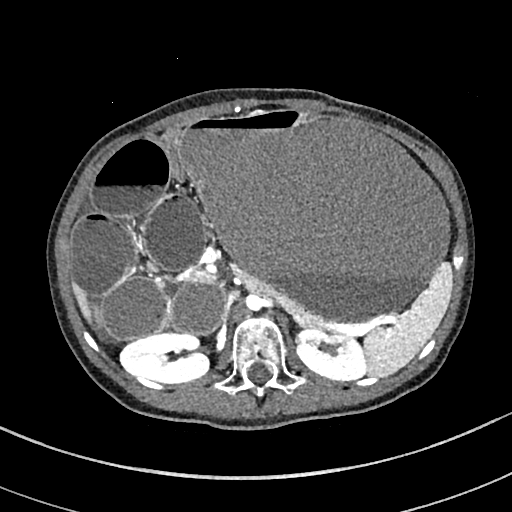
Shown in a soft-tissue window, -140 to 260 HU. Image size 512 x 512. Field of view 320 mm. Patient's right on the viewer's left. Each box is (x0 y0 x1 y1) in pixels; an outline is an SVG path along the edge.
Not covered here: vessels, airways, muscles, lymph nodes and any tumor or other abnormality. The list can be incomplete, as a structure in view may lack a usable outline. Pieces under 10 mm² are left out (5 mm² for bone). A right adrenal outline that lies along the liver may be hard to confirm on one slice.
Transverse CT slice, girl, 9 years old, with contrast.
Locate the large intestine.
Outline M179 125H183L184 128L177 136L176 154L177 159L185 173V179L183 181H178L172 176L170 159L165 150L157 142L146 138V134L149 131H155Z.
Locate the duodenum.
At (170 282 225 333); (188 109 299 130).
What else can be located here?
- Spinal canal: (248 363 270 383)
- Liver: outline M73 284H75L79 288L85 297L89 309V319L82 313L80 309L72 288Z
- Spleen: outline M444 262L451 266L452 289L447 309L434 333L396 372L386 376H369L364 339L376 328H390L408 311L429 286L434 273Z
- Stomach: outline M314 115L349 120L388 137L432 179L443 196L449 225L447 250L427 283L397 312L386 311L366 321H336L301 305L247 271L221 244L181 161L179 139L187 130L280 132L291 130L300 119Z
- Pancreas: (184 269 215 283); outline M231 263L236 264L244 273L252 278L273 288L294 304L322 317L325 325L335 333L331 334L314 327H302L281 304L250 291L233 272L230 266Z
- Small intestine: outline M136 139L148 140L164 152L168 164L166 193L182 194L195 203L203 228L204 250L199 261L189 268L165 269L146 252L143 237L146 215L121 217L119 221L138 245L136 273L154 281L165 294L166 323L158 331L140 337L104 343L92 327L88 298L71 274V230L90 212L88 192L100 167L121 145Z
- Right kidney: outline M162 333L189 334L195 336L200 342L198 347L193 350L177 348L162 352L158 356L160 363L165 364L190 354L200 353L209 360L207 371L194 379L173 383L159 382L128 372L119 359L123 349L131 342Z
- Left kidney: outline M308 329H314L328 335H348L354 338L361 348L365 361L363 375L353 380H336L325 377L309 368L296 350V337L300 332Z
- Skeleton: (84 332 97 350); (138 377 161 389); outline M252 318H267L277 327L285 350V368L290 374L305 380L290 393L281 388L266 385L273 371L262 360L254 361L246 368V375L253 384L252 387L234 393L215 387L216 383L222 382L233 373L232 353L236 329L245 320Z; (359 377 376 385); (420 340 434 357); (454 257 462 267)
- Outer skin contour: outline M221 88H303L382 110L423 133L455 167L467 194L473 222L475 261L471 296L463 325L445 360L437 372L415 391L388 405L356 415L295 423L264 431H229L161 421L130 411L94 381L72 352L54 310L46 264L50 224L72 174L87 152L118 126L184 96Z